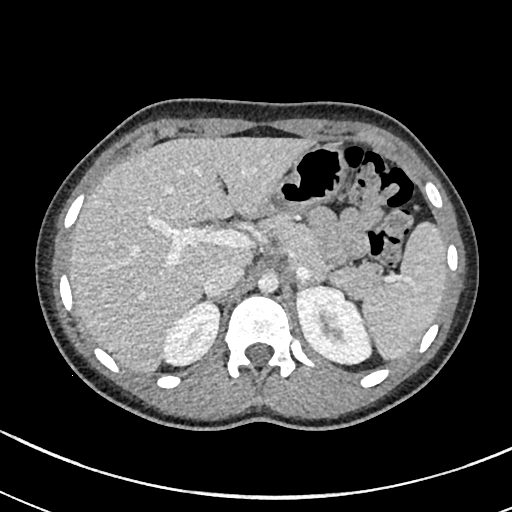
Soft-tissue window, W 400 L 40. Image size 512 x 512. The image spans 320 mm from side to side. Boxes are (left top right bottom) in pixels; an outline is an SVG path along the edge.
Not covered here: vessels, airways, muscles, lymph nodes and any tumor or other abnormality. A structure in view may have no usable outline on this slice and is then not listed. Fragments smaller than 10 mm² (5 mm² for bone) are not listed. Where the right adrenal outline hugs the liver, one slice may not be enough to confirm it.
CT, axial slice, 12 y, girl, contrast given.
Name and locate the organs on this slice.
- Liver: outline M194 137L305 138L313 142L291 162L264 202L251 215L208 219L195 224L197 242L249 248L255 253L245 273L228 294L212 299L203 293L172 322L161 341L158 367L151 372H139L111 357L84 325L70 280L71 243L87 199L112 169L163 142Z
- Right kidney: outline M207 300L216 305L220 314L217 334L210 348L189 365L174 366L166 363L163 358L162 348L168 331L190 308Z
- Vertebral canal: outline M255 343L266 344L272 349L271 357L264 365L260 366L253 364L246 354L248 347Z
- Duodenum: (255 199 277 217)
- Pancreas: outline M280 214L295 219L309 229L321 258L331 270L358 266L368 261L382 266L383 270L374 290L363 299H353L327 280L319 281L312 277L303 265H296L293 261L296 256L295 252L288 247L277 245L258 226V222L263 218Z
- Stomach: outline M324 145L335 146L343 154L345 171L337 192L326 201L301 211L285 212L277 208L272 200L277 184L306 150Z
- Left adrenal: (293 277 316 289)
- Left kidney: outline M316 286L339 290L349 302L355 304L371 344L372 354L369 357L355 364L337 363L320 354L305 339L298 319L295 297L299 291Z
- Small bowel: outline M318 206H328L338 214L349 206L381 208L383 210V217L367 226L363 231L367 247L365 256L335 267H331L326 262L305 219L306 213Z
- Large bowel: outline M347 145H358L376 151L403 168L415 183V192L409 204L413 223L403 239L399 261L393 268L370 256L366 236L368 228L384 219L385 209L382 206H356L344 195L347 171L344 147Z
- Spleen: outline M424 221L437 226L443 241L446 260L443 295L433 319L415 345L403 355L386 360L379 354L368 331L362 304L381 286L401 278L400 266L406 244L415 227Z
- Bone: outline M64 275L68 281L72 296V303L69 309H67L64 305L60 294V280Z; outline M82 195V204L78 214L74 222L66 227L64 224L66 214L73 202L79 196Z; outline M97 348L106 353L114 361L118 369L117 371L111 370L97 358L94 351Z; (157 375 179 388); outline M254 296L268 298L282 308L292 337L289 343L291 345L294 340H297L301 350L313 364L312 366L300 361L290 347L289 356L294 368L289 374L283 376L279 365L269 364L274 348L267 343L257 341L244 350L249 363L237 366L239 374L236 377L230 374L228 370L230 349L225 340L230 319L239 304Z; outline M383 369H386L388 373L379 383L368 387H364L361 384V381L364 377L372 372Z; outline M433 325L437 326V332L435 337L430 344L421 352L419 350L422 338Z; outline M428 183H431L439 193L441 198V206L437 207L430 201L426 192V185Z; (447 245 457 270)
- Body surface (skin): outline M176 98L359 104L391 116L425 147L455 188L471 220L477 244L479 279L471 316L461 339L442 367L419 390L374 417L336 429L311 431L254 422L227 429L196 431L162 425L127 411L100 395L73 370L52 338L38 298L35 256L42 220L66 177L110 132L138 110Z